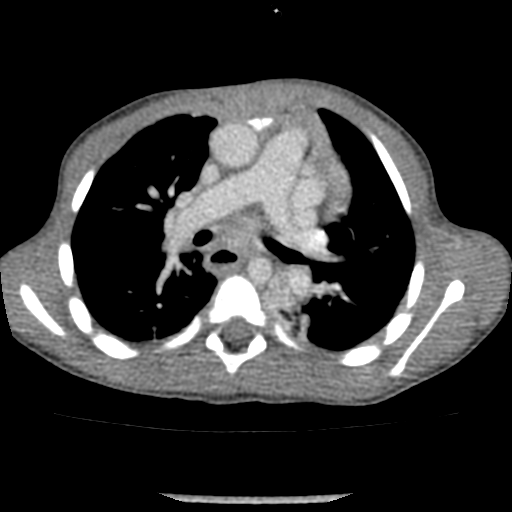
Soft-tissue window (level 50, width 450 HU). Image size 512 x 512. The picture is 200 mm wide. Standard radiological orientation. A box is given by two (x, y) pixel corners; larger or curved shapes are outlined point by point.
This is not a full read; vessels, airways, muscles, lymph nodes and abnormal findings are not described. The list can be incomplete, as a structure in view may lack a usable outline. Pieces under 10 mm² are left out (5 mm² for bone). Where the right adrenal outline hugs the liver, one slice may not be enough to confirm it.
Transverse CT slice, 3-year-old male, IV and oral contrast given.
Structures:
[{"structure": "right lung", "location": ["outline (179, 115) (192, 118) (206, 116) (215, 124) (207, 135) (207, 156) (189, 189) (176, 192) (174, 180) (166, 190) (167, 200) (152, 184) (145, 189) (163, 210) (160, 251) (164, 260) (154, 291) (159, 297) (173, 273) (176, 276) (182, 271) (189, 275) (192, 273) (182, 262) (182, 254) (198, 254) (200, 266) (214, 278) (215, 284) (206, 302) (177, 330) (163, 336) (154, 333) (144, 339) (127, 339) (102, 325) (90, 311) (74, 266) (72, 233) (86, 196) (104, 164) (144, 129)"]},
{"structure": "heart", "location": ["outline (252, 114) (278, 114) (292, 119) (306, 131) (317, 151) (331, 197) (320, 206) (315, 227) (306, 233) (294, 237) (275, 234) (258, 204) (245, 207) (213, 225) (201, 222) (192, 210) (192, 193) (210, 156) (210, 134) (225, 120)"]},
{"structure": "esophagus", "location": ["outline (219, 245) (232, 246) (237, 248) (241, 252) (243, 260) (238, 268) (229, 272) (214, 272) (208, 270) (205, 267) (204, 257) (212, 248)"]},
{"structure": "spinal canal", "location": ["outline (233, 316) (242, 317) (248, 323) (251, 330) (251, 335) (249, 339) (245, 343) (240, 345) (235, 345) (227, 342) (223, 338) (221, 332) (224, 322)"]},
{"structure": "thymus", "location": ["outline (309, 109) (314, 109) (317, 112) (331, 147) (347, 175) (350, 193) (349, 199) (345, 204) (340, 203) (334, 195) (328, 171) (313, 137) (307, 128) (296, 121) (293, 117) (296, 112)"]},
{"structure": "left lung", "location": ["outline (322, 111) (350, 124) (368, 142) (397, 195) (413, 236) (409, 277) (390, 316) (368, 336) (341, 349) (310, 338) (312, 318) (306, 309) (314, 300) (323, 302) (328, 308) (336, 299) (352, 306) (358, 305) (340, 281) (324, 277) (317, 280) (312, 268) (317, 262) (347, 267) (351, 260) (348, 249) (356, 241) (354, 229) (344, 222) (354, 198) (352, 173) (334, 144)", "(330, 225)-(349, 243)"]},
{"structure": "bones", "location": ["outline (23, 284) (28, 286) (35, 294) (48, 315) (61, 328) (64, 333) (63, 335) (54, 333) (27, 308) (20, 294) (20, 288)", "(58, 243)-(73, 285)", "(69, 297)-(91, 333)", "(72, 170)-(93, 211)", "(93, 334)-(136, 358)", "outline (196, 317) (199, 319) (199, 328) (189, 340) (175, 347) (167, 347) (165, 345) (183, 333) (191, 325)", "outline (214, 332) (223, 346) (223, 351) (230, 355) (244, 354) (248, 350) (250, 343) (258, 334) (263, 338) (265, 342) (265, 347) (259, 353) (243, 361) (233, 372) (230, 372) (227, 370) (226, 365) (215, 351) (206, 345) (207, 338)", "outline (235, 275) (240, 276) (254, 288) (259, 300) (260, 309) (265, 316) (263, 325) (251, 323) (241, 315) (233, 315) (221, 322) (210, 321) (209, 313) (214, 306) (215, 298) (220, 286) (226, 279)", "(275, 324)-(296, 347)", "(342, 345)-(379, 365)", "outline (371, 135) (373, 135) (385, 148) (402, 179) (409, 198) (409, 212) (404, 207) (394, 183) (374, 145)", "(384, 313)-(411, 344)", "outline (454, 280) (459, 280) (464, 286) (461, 298) (451, 303) (439, 314) (427, 333) (408, 356) (404, 364) (404, 367) (399, 374) (390, 374) (391, 370) (397, 364) (406, 350) (430, 321) (440, 306) (447, 287)", "(407, 262)-(423, 307)"]},
{"structure": "skin surface", "location": ["outline (279, 77) (307, 78) (339, 86) (384, 111) (408, 132) (423, 151) (444, 211) (456, 222) (483, 232) (510, 249) (511, 272) (506, 302) (510, 302) (510, 306) (491, 332) (465, 357) (441, 373) (385, 400) (359, 406) (208, 404) (140, 395) (68, 373) (26, 347) (1, 309) (4, 304) (0, 281) (1, 253) (31, 235) (46, 218) (54, 200) (62, 161) (76, 138) (104, 116) (151, 94)"]}]